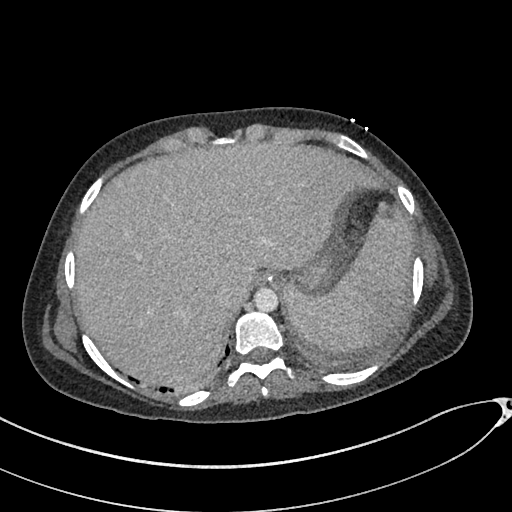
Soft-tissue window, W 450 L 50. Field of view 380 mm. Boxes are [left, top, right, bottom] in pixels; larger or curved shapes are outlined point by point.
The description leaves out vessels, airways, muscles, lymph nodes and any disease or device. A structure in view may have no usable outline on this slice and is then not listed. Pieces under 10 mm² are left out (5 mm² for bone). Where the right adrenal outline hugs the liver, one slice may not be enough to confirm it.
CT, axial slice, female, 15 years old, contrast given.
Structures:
Spinal canal at [249, 346, 269, 362]. Esophagus: [256, 268, 283, 287]; 2.3 cm². Liver: outline 248,141 294,143 336,152 375,172 392,190 362,188 350,192 341,201 322,244 305,263 293,270 263,266 253,273 245,301 227,333 219,364 210,376 186,386 141,381 122,371 103,354 78,317 74,301 75,237 82,217 110,180 143,159 185,148; 254.9 cm². Spleen at outline 381,200 393,201 400,207 411,236 408,295 397,329 383,345 361,355 331,357 311,351 299,341 290,325 282,297 283,285 287,281 306,296 326,294 355,258; 62.1 cm². Stomach at outline 336,223 344,229 351,241 353,246 352,256 344,270 328,289 319,293 307,293 296,286 289,278 289,275 306,266 317,255; 12.5 cm². Bones: [65, 252, 74, 287]; outline 99,179 101,180 101,184 97,194 90,204 81,212 80,206 84,196 92,185; outline 85,335 96,347 112,370 120,378 132,386 131,387 109,375 92,359 83,343 83,336; outline 197,391 204,391 208,392 209,394 202,401 194,405 186,406 180,404 180,400; [215, 139, 233, 143]; outline 276,358 280,358 283,361 285,367 290,370 290,374 292,377 288,374 288,371 286,369 282,368 273,369 263,378 257,376 253,372 246,371 239,376 232,386 229,385 228,379 230,375 242,363 245,362 260,366 269,363; [236, 312, 282, 354]; outline 374,366 376,366 376,369 374,371 364,379 354,383 339,385 327,382 323,378 330,374 359,372; outline 342,136 350,139 357,144 365,152 366,157 363,157 341,147 339,143; outline 399,187 406,189 413,198 414,208 411,213 406,208 399,196; [413, 258, 423, 303]. Skin surface: outline 270,107 307,108 352,120 388,146 420,179 451,226 469,276 473,310 469,331 461,346 444,360 373,395 315,413 268,421 188,423 142,419 89,405 53,388 38,373 28,355 22,311 30,275 48,224 83,164 116,136 148,122 186,114.